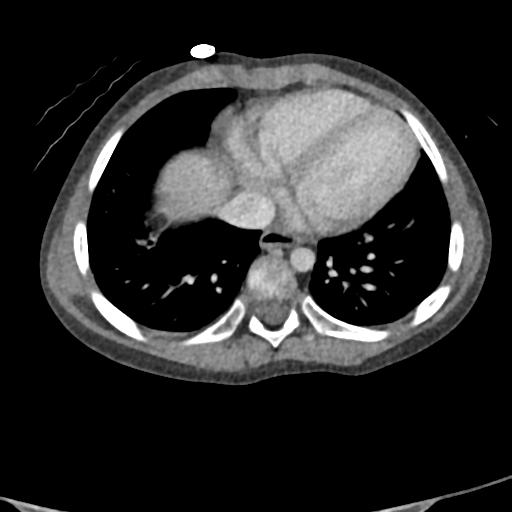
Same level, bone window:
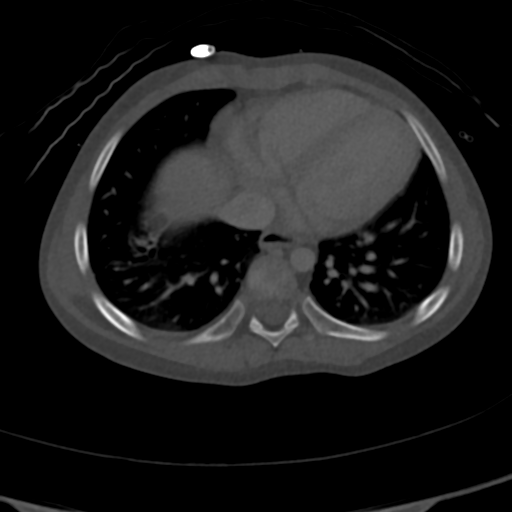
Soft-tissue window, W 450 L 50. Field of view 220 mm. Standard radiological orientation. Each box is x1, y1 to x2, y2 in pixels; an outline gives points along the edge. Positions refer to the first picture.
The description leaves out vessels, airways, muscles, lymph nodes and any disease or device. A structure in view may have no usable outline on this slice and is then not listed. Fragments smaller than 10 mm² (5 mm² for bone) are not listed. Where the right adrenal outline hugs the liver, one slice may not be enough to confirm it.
Axial CT image, 4 y, female, contrast given.
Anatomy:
- Vertebral canal: x1=260 y1=301 x2=288 y2=325
- Right lung: outline [213, 88, 231, 89, 235, 98, 214, 116, 203, 143, 179, 149, 160, 166, 143, 214, 142, 222, 147, 234, 135, 241, 149, 250, 167, 231, 212, 219, 237, 228, 259, 231, 259, 251, 249, 264, 232, 301, 211, 321, 187, 331, 150, 327, 118, 308, 96, 281, 88, 252, 87, 224, 92, 198, 118, 143, 145, 113, 181, 92]
- Left lung: outline [423, 156, 431, 163, 449, 218, 447, 257, 437, 284, 416, 303, 386, 321, 369, 321, 365, 313, 355, 323, 336, 317, 318, 302, 310, 288, 320, 253, 319, 244, 324, 240, 352, 235, 359, 248, 371, 244, 378, 233, 374, 223, 404, 194] with a hole [414, 207, 417, 221, 401, 234, 399, 230, 410, 218] with a hole [394, 219, 399, 221, 393, 229, 388, 232, 380, 230] with a hole [369, 249, 377, 255, 369, 263, 364, 255] with a hole [329, 253, 335, 258, 334, 266, 340, 277, 326, 286, 323, 283, 323, 262] with a hole [368, 262, 376, 267, 376, 271, 373, 274, 359, 273, 352, 279, 370, 306, 366, 310, 350, 290, 341, 294, 339, 281, 348, 276, 349, 263, 357, 266] with a hole [358, 281, 377, 283, 380, 289, 366, 292, 357, 285]
- Heart: outline [309, 88, 340, 90, 372, 100, 398, 116, 418, 142, 417, 158, 404, 184, 363, 223, 329, 236, 309, 236, 277, 225, 274, 220, 277, 212, 275, 201, 265, 193, 238, 188, 211, 141, 212, 125, 228, 106, 256, 96, 281, 95]
- Esophagus: x1=260 y1=230 x2=295 y2=248
- Liver: outline [190, 149, 213, 150, 231, 178, 231, 193, 223, 206, 214, 213, 193, 219, 164, 221, 158, 216, 155, 206, 158, 178, 172, 156]
- Bone: x1=73 y1=223 x2=87 y2=273; outline [117, 132, 120, 132, 119, 138, 95, 185, 90, 189, 89, 180, 94, 164, 104, 146]; outline [94, 292, 101, 295, 114, 307, 127, 316, 134, 323, 143, 339, 137, 339, 128, 335, 108, 321, 94, 303, 92, 298, 92, 294]; outline [237, 300, 243, 306, 243, 314, 235, 330, 232, 331, 226, 337, 216, 341, 189, 344, 186, 343, 187, 341, 194, 338, 216, 323, 233, 307]; outline [292, 310, 296, 313, 298, 324, 290, 332, 286, 334, 275, 346, 268, 339, 252, 331, 250, 328, 250, 321, 252, 317, 254, 317, 265, 330, 270, 332, 279, 331, 283, 328]; outline [308, 296, 321, 310, 337, 320, 346, 324, 377, 332, 386, 332, 387, 334, 383, 338, 376, 341, 362, 341, 336, 337, 328, 335, 324, 332, 320, 332, 316, 329, 303, 309, 304, 300]; outline [404, 112, 409, 113, 421, 124, 435, 145, 445, 168, 445, 179, 441, 178, 432, 160, 408, 123, 408, 120]; outline [442, 287, 448, 287, 449, 290, 441, 305, 429, 317, 419, 323, 414, 324, 413, 322, 416, 317, 416, 312, 420, 304, 426, 298]; x1=449 y1=224 x2=463 y2=269
- Body surface (skin): outline [225, 52, 253, 57, 313, 52, 355, 60, 402, 84, 437, 119, 457, 147, 479, 189, 491, 232, 489, 263, 477, 298, 446, 335, 404, 359, 366, 373, 299, 373, 226, 385, 174, 379, 129, 367, 91, 349, 62, 324, 42, 287, 40, 248, 54, 203, 82, 145, 106, 111, 147, 74, 171, 64]